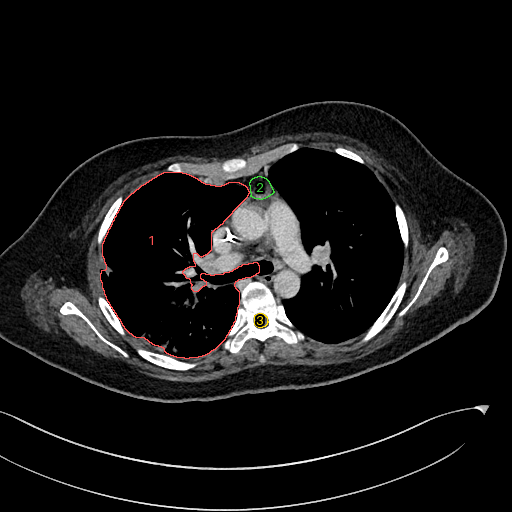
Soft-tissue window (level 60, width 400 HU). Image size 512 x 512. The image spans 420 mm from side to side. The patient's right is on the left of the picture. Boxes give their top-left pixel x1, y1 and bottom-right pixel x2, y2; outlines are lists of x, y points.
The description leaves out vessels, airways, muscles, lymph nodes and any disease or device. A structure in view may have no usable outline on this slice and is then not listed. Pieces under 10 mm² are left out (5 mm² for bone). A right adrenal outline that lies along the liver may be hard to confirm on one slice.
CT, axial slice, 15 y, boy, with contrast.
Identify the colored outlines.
1: right lung
2: thymus
3: spinal canal
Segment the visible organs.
Right lung: outline [163, 172, 186, 173, 216, 186, 239, 182, 249, 191, 247, 197, 211, 233, 211, 250, 201, 257, 194, 253, 195, 266, 182, 272, 190, 279, 191, 288, 197, 291, 206, 284, 200, 278, 201, 273, 222, 274, 242, 264, 257, 262, 259, 265, 258, 273, 234, 284, 239, 291, 239, 305, 225, 339, 215, 349, 198, 357, 170, 355, 162, 347, 129, 333, 107, 301, 100, 280, 101, 270, 106, 268, 102, 243, 120, 206, 141, 185]
Thymus: x1=249 y1=176 x2=274 y2=199
Spinal canal: x1=254 y1=313 x2=268 y2=327
Esophagus: x1=261 y1=275 x2=273 y2=284
Left lung: outline [301, 148, 330, 152, 362, 164, 390, 198, 403, 245, 399, 278, 383, 310, 360, 333, 334, 343, 320, 341, 305, 333, 288, 318, 284, 308, 284, 302, 298, 294, 302, 279, 314, 267, 325, 273, 329, 266, 331, 289, 338, 276, 330, 256, 330, 241, 317, 243, 310, 250, 306, 248, 302, 222, 268, 177, 277, 162] with a hole [348, 291, 352, 294, 353, 307, 349, 302]
Skeleton: outline [66, 302, 71, 302, 85, 316, 97, 332, 105, 340, 118, 347, 126, 354, 124, 355, 108, 343, 106, 343, 79, 315, 61, 313, 60, 309]; outline [120, 198, 121, 202, 105, 233, 99, 241, 98, 235, 104, 219, 112, 205]; outline [100, 298, 102, 298, 110, 307, 117, 318, 123, 333, 120, 333, 104, 315, 99, 305]; outline [139, 350, 167, 356, 178, 362, 193, 364, 193, 366, 187, 369, 171, 369, 168, 367, 163, 367, 143, 357, 139, 353]; x1=169 y1=164 x2=179 y2=171; x1=224 y1=161 x2=245 y2=171; outline [251, 282, 263, 284, 269, 290, 275, 305, 283, 308, 283, 312, 291, 324, 289, 325, 279, 319, 277, 321, 295, 335, 296, 342, 288, 343, 279, 336, 273, 335, 264, 340, 253, 337, 248, 338, 236, 352, 232, 352, 226, 347, 226, 343, 228, 341, 231, 343, 238, 333, 230, 334, 238, 317, 238, 311, 246, 309, 243, 303, 242, 291] with a hole [260, 311, 267, 316, 269, 322, 268, 326, 263, 329, 259, 329, 253, 324, 254, 315]; outline [339, 148, 352, 152, 362, 160, 358, 161, 351, 157, 338, 153, 336, 150]; outline [403, 284, 405, 284, 403, 295, 392, 316, 377, 333, 368, 339, 365, 339, 375, 322, 390, 303, 395, 293]; outline [397, 206, 401, 210, 407, 226, 406, 244, 402, 238, 396, 216]; outline [441, 247, 446, 249, 448, 253, 448, 258, 432, 268, 427, 275, 425, 282, 418, 295, 401, 315, 400, 313, 413, 300, 418, 292, 418, 289, 426, 276, 429, 267, 436, 256, 437, 251]
Outer skin contour: outline [325, 101, 356, 102, 390, 114, 441, 163, 493, 205, 505, 230, 507, 250, 495, 293, 474, 317, 397, 361, 342, 381, 302, 389, 176, 403, 141, 399, 101, 387, 54, 367, 0, 338, 0, 253, 28, 228, 63, 180, 80, 164, 123, 142, 154, 136, 221, 134, 295, 106]